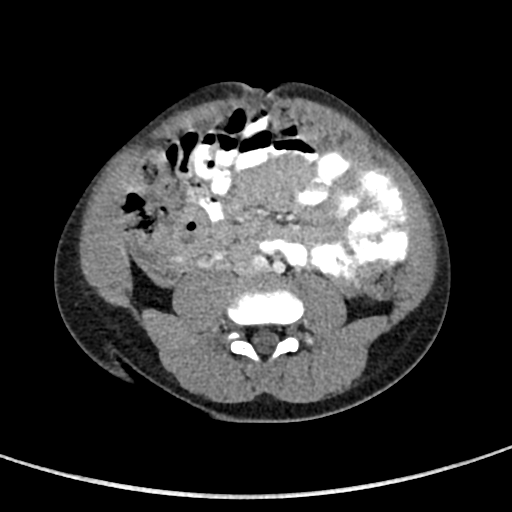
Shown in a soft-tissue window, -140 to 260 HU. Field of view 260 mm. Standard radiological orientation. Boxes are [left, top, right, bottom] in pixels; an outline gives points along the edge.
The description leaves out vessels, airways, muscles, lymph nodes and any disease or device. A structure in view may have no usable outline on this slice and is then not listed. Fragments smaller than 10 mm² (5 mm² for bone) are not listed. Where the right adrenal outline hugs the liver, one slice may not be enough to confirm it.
CT, axial slice, boy, 4 years old, contrast given.
Structures:
[{"structure": "large intestine", "location": ["outline 215,109 228,111 209,129 189,129 180,133 162,152 166,165 181,183 185,198 204,208 212,229 209,248 190,265 173,288 166,289 154,284 134,259 118,222 119,203 137,166 168,132 195,116", "outline 279,100 319,114 346,128 364,141 378,155 381,164 376,167 359,166 339,149 331,147 320,149 316,147 302,134 296,122 281,123 277,120 272,109", "[357, 259, 402, 300]"], "area": "about 34.4 cm² on this slice"},
{"structure": "small intestine", "location": ["outline 244,103 270,105 273,117 281,125 296,124 302,137 320,151 338,150 359,168 386,167 390,170 399,183 409,215 405,261 377,257 362,262 356,269 360,294 355,297 345,295 318,271 290,265 274,253 250,255 236,263 228,273 196,269 194,263 212,246 212,219 200,203 186,197 181,180 166,162 164,150 184,132 213,129 236,105"], "area": "about 72.3 cm² on this slice"},
{"structure": "skeleton", "location": ["[228, 291, 303, 324]", "[230, 340, 257, 360]", "[273, 337, 298, 357]"]},
{"structure": "outer skin contour", "location": ["outline 228,81 255,86 301,82 341,98 363,115 411,165 433,198 443,222 451,260 451,284 446,312 435,339 402,378 349,409 316,419 276,423 239,423 209,417 92,359 73,339 60,314 54,289 56,249 74,201 97,163 124,135 162,106 195,88"]}]